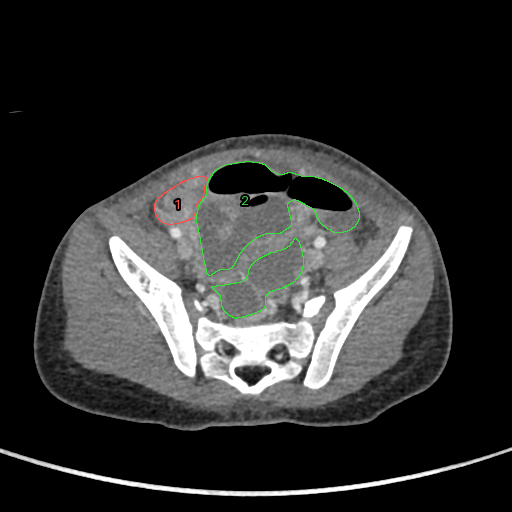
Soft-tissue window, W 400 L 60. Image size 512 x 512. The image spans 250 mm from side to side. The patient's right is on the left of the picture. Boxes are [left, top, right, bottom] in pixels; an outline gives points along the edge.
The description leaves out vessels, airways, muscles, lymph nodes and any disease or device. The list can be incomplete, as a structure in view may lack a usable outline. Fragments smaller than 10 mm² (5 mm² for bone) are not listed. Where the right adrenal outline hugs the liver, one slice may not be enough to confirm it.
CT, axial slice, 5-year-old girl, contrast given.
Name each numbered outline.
1: small intestine
2: large intestine
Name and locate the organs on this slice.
- Small intestine: [154, 176, 206, 224]
- Large intestine: outline 244,161 265,164 278,174 292,172 315,176 339,186 357,205 357,223 347,231 333,232 319,222 312,208 294,199 287,204 291,219 288,228 280,233 257,237 242,250 231,268 208,275 196,223 198,205 206,194 208,179 217,168; outline 294,238 299,241 303,256 302,270 295,281 270,291 265,297 265,306 260,311 236,318 228,315 221,306 220,296 211,286 242,281 255,260 270,252 285,248
- Bones: outline 113,236 117,236 137,256 180,289 181,300 191,325 196,356 192,376 184,373 176,365 155,318 118,271 109,245 109,240; outline 200,318 234,328 306,321 311,326 313,339 305,361 296,374 276,381 258,393 243,393 223,379 207,375 203,369 201,358 209,351 196,339 with a hole 220,338 233,343 241,352 230,362 213,350 214,343 with a hole 278,342 287,343 290,348 290,359 283,367 265,358 267,350 with a hole 251,362 263,362 272,370 254,386 249,387 235,375 233,369 237,365; [303, 296, 324, 317]; outline 401,226 410,227 411,233 396,270 360,312 339,350 328,380 317,388 305,385 304,380 317,339 336,306 334,293 362,276 384,254
- Skin surface: outline 263,133 306,137 349,154 388,181 423,215 441,251 452,303 451,346 445,366 436,380 420,393 370,421 341,427 276,424 180,430 89,413 58,399 45,386 36,368 34,326 50,262 72,223 90,206 182,154 224,138